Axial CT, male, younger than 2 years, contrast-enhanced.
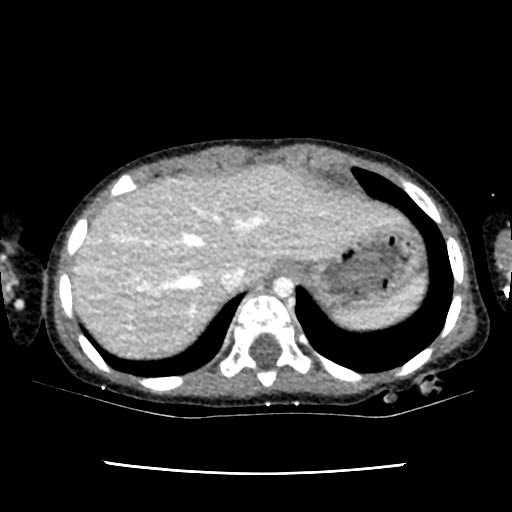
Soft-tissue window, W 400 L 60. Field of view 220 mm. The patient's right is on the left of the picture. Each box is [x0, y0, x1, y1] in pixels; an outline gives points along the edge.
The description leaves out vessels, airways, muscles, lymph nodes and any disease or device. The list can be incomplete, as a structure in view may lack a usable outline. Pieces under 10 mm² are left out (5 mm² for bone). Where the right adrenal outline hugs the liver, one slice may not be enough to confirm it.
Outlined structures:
| Organ or tissue | Where |
|---|---|
| Liver | outline 260,163 305,168 309,173 303,183 310,190 324,194 353,190 363,194 401,214 414,232 382,228 355,237 320,259 274,259 258,279 225,303 192,343 171,356 134,360 119,357 104,348 78,315 70,279 70,263 83,243 93,217 116,198 162,176 225,171 |
| Right lung | outline 237,296 240,297 239,302 218,351 210,360 195,369 179,374 156,377 134,375 110,365 99,349 127,360 148,361 170,358 191,346 225,304 |
| Spinal canal | outline 261,334 270,335 275,338 278,341 281,348 281,352 275,364 265,368 260,367 249,352 249,349 255,338 |
| Esophagus | outline 280,258 294,258 304,261 305,269 303,273 297,276 279,275 274,273 270,267 275,260 |
| Left lung | outline 356,168 390,181 435,223 445,243 453,280 445,321 435,338 401,365 378,372 355,371 319,353 310,343 295,312 296,293 298,288 303,288 338,327 350,332 372,332 403,322 420,307 426,296 429,269 426,246 420,232 399,209 369,195 353,173 |
| Heart | outline 319,171 330,171 339,174 347,181 347,187 338,192 322,192 308,187 305,184 307,179 312,174 |
| Stomach | outline 383,229 419,236 426,255 424,267 379,302 327,311 308,284 310,262 328,258 356,238 |
| Spleen | outline 423,271 427,272 428,277 421,302 410,315 401,321 375,329 349,329 338,325 330,318 331,314 340,310 374,305 384,301 |
| Skeleton | [60, 276, 71, 313]; [68, 220, 87, 252]; [80, 337, 106, 369]; [112, 176, 134, 194]; [144, 376, 180, 390]; outline 256,297 273,298 287,310 289,315 287,324 293,330 295,344 309,360 309,367 306,371 301,372 288,364 279,364 281,346 273,334 263,331 253,339 248,348 248,354 254,365 245,366 230,376 222,372 221,364 231,353 235,343 234,331 239,325 240,309 246,301; [259, 372, 275, 385]; [323, 359, 359, 381]; [401, 350, 430, 374]; [405, 183, 439, 219]; [444, 297, 461, 333]; [448, 239, 463, 280] |
| Outer skin contour | outline 292,136 343,142 404,164 422,176 471,230 478,230 498,216 510,218 510,297 493,305 487,335 476,353 448,372 390,387 374,399 355,405 206,409 140,401 85,383 48,344 37,339 26,341 14,332 1,306 4,302 0,280 2,221 13,223 33,248 43,250 52,243 78,203 101,180 137,158 204,140 |